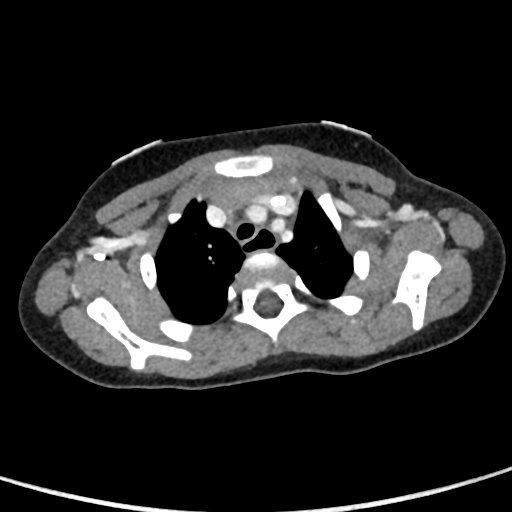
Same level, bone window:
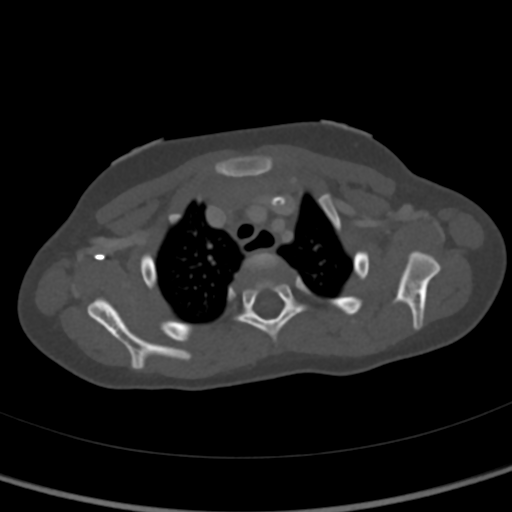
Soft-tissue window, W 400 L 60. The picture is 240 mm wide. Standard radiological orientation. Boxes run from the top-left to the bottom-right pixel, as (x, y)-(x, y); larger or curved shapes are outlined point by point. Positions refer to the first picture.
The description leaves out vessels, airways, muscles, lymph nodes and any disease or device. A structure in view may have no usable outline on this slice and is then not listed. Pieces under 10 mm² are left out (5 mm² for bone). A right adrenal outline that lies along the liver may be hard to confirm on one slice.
Axial CT, male, 2 years old, with contrast.
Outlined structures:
[{"structure": "vertebral canal", "location": ["outline (264, 289) (268, 289) (276, 293) (282, 303) (281, 310) (272, 317) (260, 316) (255, 308) (256, 299) (259, 293)"]},
{"structure": "right lung", "location": ["outline (193, 200) (204, 204) (207, 223) (224, 230) (240, 247) (263, 230) (269, 234) (267, 247) (244, 252) (241, 264) (227, 287) (222, 313) (206, 323) (190, 323) (174, 314) (160, 291) (156, 271) (156, 256) (168, 228) (182, 217)"]},
{"structure": "left lung", "location": ["outline (305, 194) (314, 200) (325, 215) (344, 252) (351, 259) (351, 272) (334, 297) (316, 294) (304, 282) (298, 271) (277, 251) (284, 244) (290, 244) (294, 240) (300, 205)"]},
{"structure": "thymus", "location": ["outline (271, 174) (279, 176) (285, 183) (285, 186) (281, 191) (267, 192) (257, 195) (233, 209) (222, 207) (211, 199) (210, 187) (216, 180) (223, 178) (246, 178)"]},
{"structure": "esophagus", "location": ["outline (260, 227) (268, 228) (275, 235) (277, 241) (274, 247) (268, 250) (258, 250) (251, 253) (244, 252) (242, 249) (242, 244) (249, 240)"]},
{"structure": "bone", "location": ["outline (97, 298) (103, 298) (110, 303) (128, 329) (138, 337) (151, 343) (183, 349) (191, 355) (190, 358) (185, 360) (151, 354) (145, 358) (142, 368) (133, 368) (131, 366) (131, 356) (127, 348) (102, 325) (88, 315) (88, 305)", "(140, 254)-(155, 288)", "outline (167, 320) (173, 320) (189, 325) (191, 327) (191, 331) (188, 338) (182, 342) (172, 339) (166, 335) (160, 328) (160, 324)", "outline (240, 155) (265, 156) (271, 160) (271, 167) (267, 171) (259, 173) (257, 175) (243, 175) (240, 177) (236, 177) (233, 175) (225, 175) (222, 173) (218, 173) (216, 171) (215, 166) (217, 163)", "outline (266, 281) (275, 286) (279, 284) (288, 285) (294, 300) (298, 304) (302, 304) (306, 307) (303, 311) (297, 313) (283, 325) (278, 331) (275, 340) (266, 332) (248, 323) (240, 322) (235, 319) (235, 317) (241, 314) (244, 310) (242, 301) (243, 291) (246, 289) (254, 289) (257, 284) with a hole (265, 286) (274, 290) (284, 302) (282, 310) (275, 318) (264, 319) (252, 309) (257, 293)", "(246, 253)-(277, 267)", "(295, 276)-(308, 293)", "(318, 193)-(341, 229)", "(330, 295)-(361, 315)", "(354, 251)-(369, 279)", "outline (416, 250) (432, 256) (441, 267) (427, 285) (423, 320) (418, 329) (415, 329) (412, 325) (412, 314) (409, 306) (403, 302) (393, 302) (402, 272) (408, 260) (408, 255)"]},
{"structure": "body surface (skin)", "location": ["outline (296, 122) (324, 122) (369, 135) (410, 170) (460, 194) (487, 215) (505, 245) (507, 266) (491, 304) (466, 333) (436, 349) (356, 373) (295, 373) (209, 389) (106, 387) (69, 371) (36, 346) (24, 329) (18, 309) (26, 273) (40, 249) (69, 216) (88, 187) (111, 164) (122, 162) (161, 140)"]}]